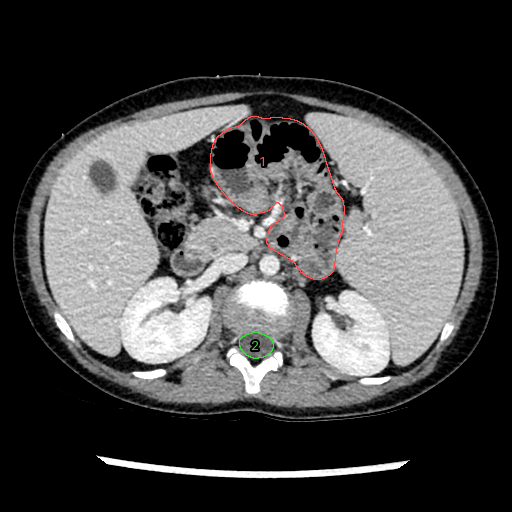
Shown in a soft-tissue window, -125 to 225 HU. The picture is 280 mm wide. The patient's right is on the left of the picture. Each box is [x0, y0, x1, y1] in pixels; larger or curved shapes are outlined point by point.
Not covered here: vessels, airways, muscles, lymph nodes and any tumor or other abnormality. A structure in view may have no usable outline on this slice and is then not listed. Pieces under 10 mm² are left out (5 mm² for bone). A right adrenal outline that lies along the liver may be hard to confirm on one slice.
Transverse CT slice, 9 y, boy, contrast-enhanced.
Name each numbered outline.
1: small intestine
2: spinal canal
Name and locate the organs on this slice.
Spinal canal: [239, 332, 273, 358]
Liver: outline 228,105 245,107 230,120 181,148 166,152 147,151 132,177 129,188 159,249 159,258 123,307 117,330 119,349 113,355 97,351 76,333 65,318 48,280 44,228 50,190 56,176 74,154 107,132 183,112 with a hole 97,157 111,161 118,172 116,191 109,197 98,194 88,179 88,165; 58.3 cm²
Gallbladder: [89, 159, 116, 195]; 2.3 cm²
Spleen: outline 310,112 358,118 399,137 434,167 457,209 463,240 457,292 435,337 407,364 399,364 393,359 390,326 383,312 337,268 340,245 366,224 364,190 340,171 306,121 304,117; 63.8 cm²
Pancreas: [186, 217, 257, 257]; [345, 207, 365, 234]; 6.9 cm²
Duodenum: [170, 244, 209, 276]; 2.7 cm²
Small intestine: outline 250,116 297,120 312,131 322,148 334,187 344,205 334,269 324,278 313,279 304,275 291,260 266,243 270,226 284,215 277,202 267,211 247,213 225,196 212,177 210,153 214,140; 41.4 cm²
Large intestine: outline 149,153 174,153 177,156 180,164 180,179 190,192 193,201 193,207 187,214 188,232 182,243 167,257 150,230 131,186 132,180 144,165; 12.5 cm²
Right kidney: outline 164,277 173,278 178,289 177,299 164,306 168,310 178,311 205,296 210,298 207,331 192,350 176,359 159,364 137,361 122,344 120,322 133,294 145,283; 16.7 cm²
Left kidney: outline 346,289 367,297 379,310 387,325 390,358 387,365 373,375 355,376 337,369 321,357 312,342 312,325 319,311 325,312 342,329 351,325 351,318 342,311 338,300 339,293; 14.3 cm²
Bones: [56, 315, 72, 338]; [136, 370, 163, 378]; outline 232,349 234,349 243,356 253,367 256,367 276,353 279,353 281,355 281,362 275,369 268,371 263,376 259,383 259,389 255,393 250,393 246,389 246,383 241,372 230,362 228,354; [239, 282, 287, 314]; [362, 378, 386, 383]; [442, 325, 451, 337]
Skin surface: outline 232,74 319,78 383,96 431,127 455,152 477,184 497,239 498,269 493,306 485,330 470,355 449,376 419,397 385,413 323,421 286,421 252,413 193,416 167,413 126,403 99,390 63,363 32,326 16,282 13,232 22,189 39,158 73,126 125,96 179,78